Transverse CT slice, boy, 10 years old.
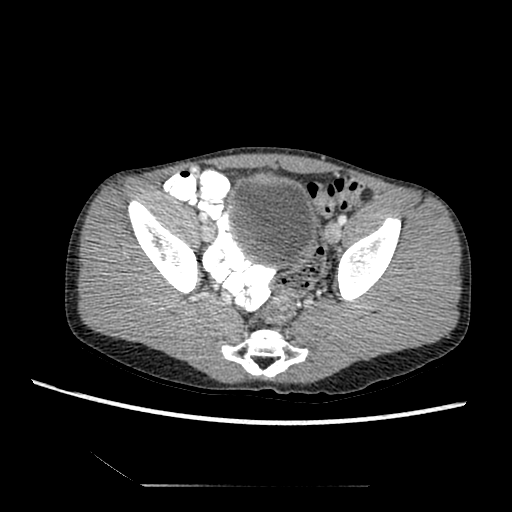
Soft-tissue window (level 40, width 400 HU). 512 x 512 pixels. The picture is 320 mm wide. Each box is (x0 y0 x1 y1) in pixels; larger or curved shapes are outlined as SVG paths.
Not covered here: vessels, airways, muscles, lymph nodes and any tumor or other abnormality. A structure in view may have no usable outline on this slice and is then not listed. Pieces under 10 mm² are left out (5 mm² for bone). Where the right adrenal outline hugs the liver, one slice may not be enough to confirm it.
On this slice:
- Small bowel: outline M193 165L214 168L228 178L227 227L231 239L247 260L273 270L268 283L270 295L253 311L240 309L228 291L213 282L202 263L204 250L218 234V222L207 212L162 188L172 174Z
- Large bowel: outline M318 238L322 239L327 247L328 267L324 276L314 284L313 288L308 293L299 299H296L286 293L273 292L271 288L272 278L288 269L303 265L310 258Z; outline M344 174H352L362 181L364 186L359 196L349 209L334 213L324 220H319L304 183L307 181H332Z
- Bladder: outline M242 178L280 179L303 188L313 210L315 235L310 252L302 263L288 267L267 266L251 261L240 251L230 231L228 210L234 187Z
- Rectum: outline M279 296H286L290 298L295 304L296 311L293 317L284 325L273 326L267 322L262 317L261 314L267 303L273 298Z
- Bone: outline M132 201H137L144 206L164 228L182 240L192 250L198 271V279L192 290L185 293L176 289L146 255L135 235L129 216L128 207Z; outline M258 330L277 332L287 345L294 348L306 349L307 354L305 358L302 361L290 364L283 371L269 377L262 373L258 375L252 374L241 364L224 357L221 350L222 346L235 347L243 343Z with a hole M257 355L272 357L274 362L263 370L253 361V358Z; outline M388 217L399 220L400 230L387 267L364 293L352 300L344 299L340 293L337 279L341 257L349 247L377 230Z
- Body surface (skin): outline M248 146L293 148L324 154L377 174L416 184L438 196L461 225L471 263L469 322L456 346L423 367L359 391L340 395H292L210 390L172 383L123 365L80 341L72 332L65 311L66 258L76 220L94 191L118 172Z